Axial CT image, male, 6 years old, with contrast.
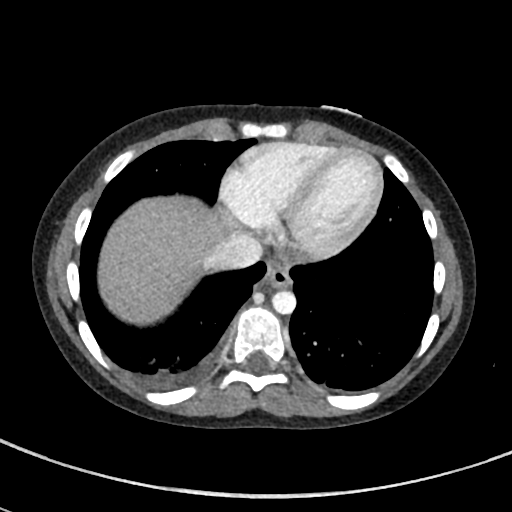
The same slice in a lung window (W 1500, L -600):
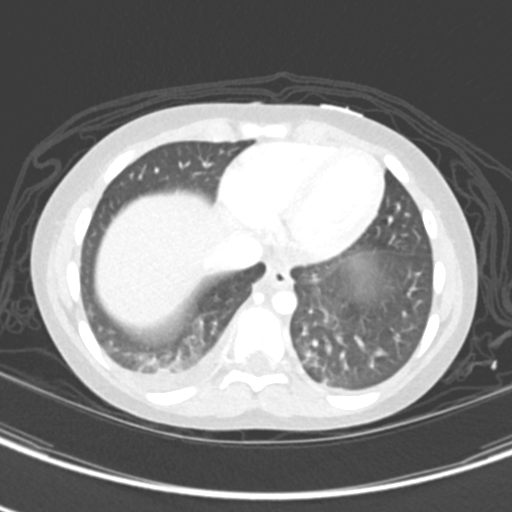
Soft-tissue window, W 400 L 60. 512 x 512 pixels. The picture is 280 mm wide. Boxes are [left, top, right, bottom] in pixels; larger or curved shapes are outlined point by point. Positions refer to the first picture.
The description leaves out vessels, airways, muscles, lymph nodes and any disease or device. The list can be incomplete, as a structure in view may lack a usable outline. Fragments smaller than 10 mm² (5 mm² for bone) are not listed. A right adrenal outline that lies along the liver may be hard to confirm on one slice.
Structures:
[{"structure": "spinal canal", "location": ["[247, 350, 269, 375]"]},
{"structure": "right lung", "location": ["outline 185,140 250,140 252,143 224,169 211,200 185,189 151,193 134,199 111,219 99,244 93,273 95,295 101,306 127,331 155,338 170,332 179,323 194,296 209,280 258,263 262,263 265,270 251,285 248,297 205,353 198,356 193,352 192,361 187,363 178,351 173,360 163,364 155,356 140,354 137,358 141,364 129,369 108,354 88,321 80,287 82,244 106,187 148,151"]},
{"structure": "left lung", "location": ["outline 386,168 416,200 432,242 433,308 417,351 396,375 363,391 329,389 307,377 290,343 288,320 296,305 290,269 297,264 335,256 359,236 376,212"]},
{"structure": "heart", "location": ["outline 269,142 348,147 369,154 379,164 383,179 377,208 359,234 339,252 322,258 299,257 232,227 221,217 218,194 225,173 244,152"]},
{"structure": "esophagus", "location": ["[270, 269, 289, 288]"]},
{"structure": "liver", "location": ["outline 172,194 199,198 209,207 215,205 220,220 231,233 212,247 201,277 170,316 145,327 131,325 111,313 98,292 97,271 102,244 113,222 134,203 144,198"]},
{"structure": "skeleton", "location": ["[67, 263, 79, 299]", "outline 85,209 89,210 90,217 87,227 81,240 78,243 76,241 74,234 75,224 78,217", "outline 80,322 84,322 89,328 99,348 101,357 107,366 100,363 87,348 79,332", "outline 127,152 131,152 131,157 125,165 107,181 104,177 110,165 119,156", "outline 190,387 192,387 195,390 194,393 188,398 173,404 165,405 156,403 151,401 147,397 147,395 150,393 165,393", "outline 233,370 251,374 256,377 264,375 282,374 286,378 286,380 284,382 268,383 257,391 254,390 247,382 240,380 231,381 221,387 224,379", "[235, 308, 283, 362]", "[243, 124, 285, 136]", "[328, 393, 377, 409]", "[385, 156, 407, 181]", "outline 433,315 436,315 438,317 437,329 429,345 419,355 425,331 429,320", "[423, 210, 437, 237]", "[434, 262, 445, 292]"]},
{"structure": "outer skin contour", "location": ["outline 202,104 343,108 400,135 442,177 463,215 471,238 475,258 475,299 469,326 457,352 439,377 413,401 383,417 341,427 188,427 156,421 118,407 90,388 67,362 44,321 32,277 34,237 50,198 69,172 97,144 119,128 155,112"]}]